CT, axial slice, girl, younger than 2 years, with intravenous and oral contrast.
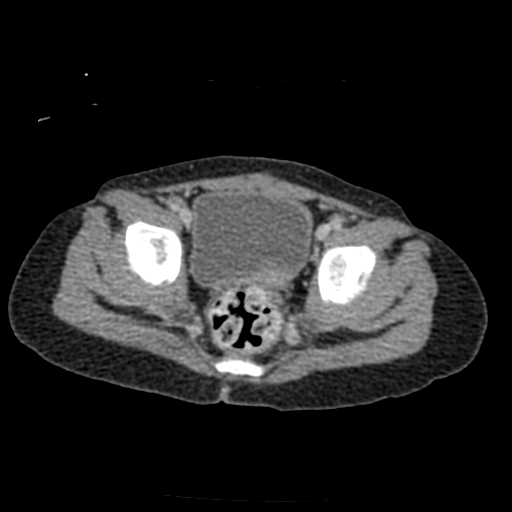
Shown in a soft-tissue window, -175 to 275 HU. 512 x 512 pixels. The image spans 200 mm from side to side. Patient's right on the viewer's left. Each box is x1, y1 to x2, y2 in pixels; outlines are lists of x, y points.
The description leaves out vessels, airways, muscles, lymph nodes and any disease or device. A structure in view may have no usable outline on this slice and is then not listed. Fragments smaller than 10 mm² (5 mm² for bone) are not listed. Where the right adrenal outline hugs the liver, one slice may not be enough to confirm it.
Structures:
| Organ or tissue | Where |
|---|---|
| Urinary bladder | outline [218, 191, 272, 195, 304, 205, 311, 214, 312, 229, 307, 258, 300, 271, 294, 276, 279, 272, 217, 286, 197, 282, 191, 273, 193, 204, 200, 195] |
| Rectum | outline [244, 286, 259, 286, 269, 290, 277, 298, 282, 310, 283, 323, 278, 339, 261, 351, 229, 350, 216, 344, 210, 335, 208, 311, 212, 302, 224, 291] |
| Uterus and cervix | x1=249 y1=275 x2=289 y2=290 |
| Bones | outline [139, 221, 171, 230, 178, 238, 181, 249, 180, 267, 178, 274, 171, 282, 166, 279, 154, 285, 145, 281, 131, 269, 125, 243, 126, 230, 128, 226]; x1=216 y1=360 x2=261 y2=375; outline [348, 246, 366, 246, 375, 256, 373, 268, 365, 280, 364, 288, 347, 302, 335, 303, 331, 300, 325, 301, 322, 299, 318, 285, 321, 261, 328, 250] |
| Skin surface | outline [221, 155, 271, 157, 320, 168, 386, 196, 418, 225, 450, 246, 472, 271, 486, 305, 485, 334, 472, 360, 459, 371, 398, 397, 333, 409, 279, 410, 193, 403, 99, 381, 54, 365, 21, 341, 9, 318, 10, 291, 30, 247, 56, 216, 120, 176, 175, 162] |